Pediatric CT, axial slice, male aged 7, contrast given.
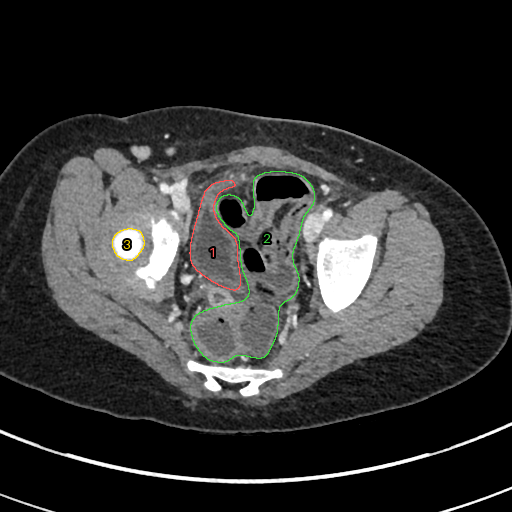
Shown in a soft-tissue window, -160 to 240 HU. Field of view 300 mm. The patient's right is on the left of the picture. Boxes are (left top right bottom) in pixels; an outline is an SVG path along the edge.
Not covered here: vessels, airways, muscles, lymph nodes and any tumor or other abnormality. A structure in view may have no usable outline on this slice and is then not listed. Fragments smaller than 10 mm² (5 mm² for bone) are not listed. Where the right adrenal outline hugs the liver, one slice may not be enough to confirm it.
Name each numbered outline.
1: bladder
2: large bowel
3: upper right femur
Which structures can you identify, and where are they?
- Upper right femur: (112 228 144 260)
- Bladder: outline M224 180H232L235 185L224 189L217 195L213 210L218 221L235 238L237 244L240 285L235 290L218 285L197 271L191 263L189 253L191 237L204 191L211 184Z
- Large bowel: outline M270 171L299 174L314 191L313 204L303 217L292 253L299 277L298 287L295 294L279 307L277 333L264 357L236 355L224 362L212 361L203 356L194 344L190 331L192 319L203 310L241 301L249 292L241 267L238 237L220 219L216 204L221 196L234 195L250 215L254 207L253 180L257 175Z
- Remaining bones: outline M161 219L165 220L171 229L177 234L179 240L175 255L167 271L158 280L154 281L153 287H148L146 281L137 275L136 272L140 268L145 267L150 262V256L154 249L152 220L156 224Z; outline M190 360L204 366L212 367L214 366L232 369L242 368L264 371H273L278 369L281 372V376L272 377L262 382L257 388V393L251 395H243L240 390L245 388L250 383L248 379L243 381H228L216 375H213L212 378L220 387L219 389L214 391L209 389L205 385L207 378L204 373L201 371L189 369L187 364Z; outline M365 235L374 236L377 240L368 278L356 298L335 312L325 304L320 291L317 276L319 245L326 238L356 240Z
- Body surface (skin): outline M185 105L326 124L395 150L440 177L476 210L510 268V340L475 375L419 403L307 431L272 435L194 433L149 421L119 419L65 405L1 379V169L38 133L66 118L88 113L129 115Z